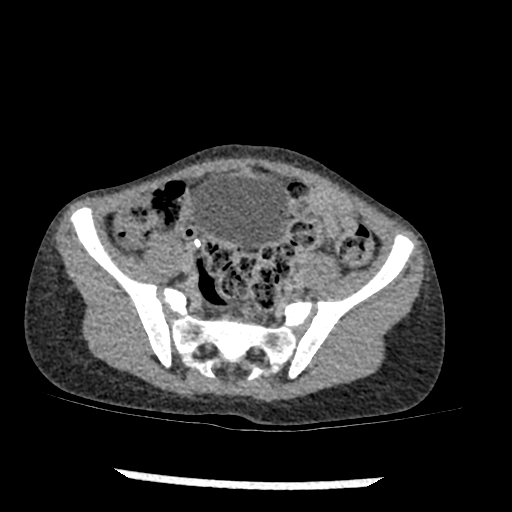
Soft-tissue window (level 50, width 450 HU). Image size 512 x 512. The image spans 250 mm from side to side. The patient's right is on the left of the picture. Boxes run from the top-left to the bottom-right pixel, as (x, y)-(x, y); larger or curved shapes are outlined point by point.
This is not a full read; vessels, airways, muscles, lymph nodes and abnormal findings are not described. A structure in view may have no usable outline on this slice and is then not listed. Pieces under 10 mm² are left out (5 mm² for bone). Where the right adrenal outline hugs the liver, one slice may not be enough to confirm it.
Axial CT image, 4 y, boy, contrast-enhanced.
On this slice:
[{"structure": "large intestine", "location": ["(112, 217)-(131, 248)", "(188, 182)-(200, 192)", "outline (283, 177) (299, 179) (311, 187) (311, 208) (323, 219) (321, 245) (297, 254) (295, 270) (272, 310) (212, 314) (190, 276) (192, 264) (202, 247) (201, 237) (250, 249) (276, 240) (289, 221) (290, 196) (282, 182)", "(336, 224)-(374, 269)"]},
{"structure": "small intestine", "location": ["outline (173, 179) (182, 179) (185, 182) (185, 189) (191, 199) (196, 236) (185, 240) (168, 233) (153, 232) (147, 237) (146, 246) (134, 247) (116, 210) (132, 196)", "(311, 184)-(357, 238)"]},
{"structure": "urinary bladder", "location": ["outline (231, 172) (266, 175) (283, 186) (287, 198) (286, 221) (280, 234) (271, 241) (255, 247) (243, 246) (212, 237) (198, 227) (193, 208) (196, 190) (205, 179)"]},
{"structure": "skeleton", "location": ["outline (83, 207) (91, 210) (98, 239) (115, 266) (130, 279) (156, 287) (156, 297) (161, 303) (169, 330) (170, 364) (168, 366) (162, 363) (152, 349) (130, 295) (88, 253) (79, 240) (71, 216) (76, 210)", "outline (399, 234) (413, 244) (401, 270) (390, 282) (338, 319) (309, 363) (295, 377) (289, 376) (295, 347) (285, 361) (275, 364) (278, 368) (273, 371) (274, 365) (259, 345) (251, 345) (231, 361) (212, 341) (205, 339) (189, 356) (193, 362) (202, 364) (213, 361) (210, 368) (213, 377) (187, 364) (176, 347) (172, 326) (174, 320) (184, 316) (164, 300) (167, 289) (183, 295) (186, 314) (192, 318) (227, 320) (267, 329) (280, 328) (285, 324) (287, 305) (309, 302) (312, 305) (303, 322) (288, 327) (296, 347) (317, 313) (317, 303) (340, 301) (361, 289) (381, 269)", "(248, 367)-(262, 379)"]},
{"structure": "outer skin contour", "location": ["outline (229, 144) (279, 147) (312, 158) (401, 216) (420, 234) (429, 250) (441, 292) (445, 336) (439, 373) (419, 403) (404, 411) (373, 417) (293, 426) (261, 425) (230, 416) (177, 415) (92, 401) (60, 389) (37, 367) (25, 338) (25, 301) (38, 249) (59, 211) (88, 192) (147, 176) (200, 150)"]}]